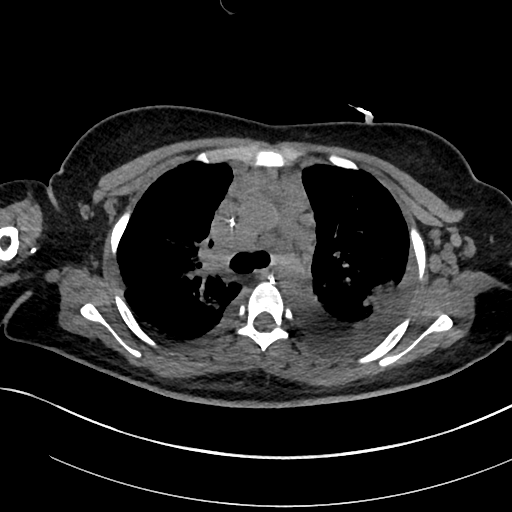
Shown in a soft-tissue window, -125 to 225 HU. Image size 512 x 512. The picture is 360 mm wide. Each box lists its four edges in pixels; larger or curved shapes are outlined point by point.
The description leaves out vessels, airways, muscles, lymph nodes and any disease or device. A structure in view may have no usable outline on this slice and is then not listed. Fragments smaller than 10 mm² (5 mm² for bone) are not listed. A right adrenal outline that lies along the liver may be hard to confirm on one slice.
Axial CT image, 15-year-old girl.
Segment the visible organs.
Right lung: outline (187, 162) (225, 164) (233, 177) (213, 212) (208, 233) (200, 241) (193, 242) (196, 248) (196, 253) (190, 258) (193, 267) (182, 275) (190, 280) (200, 280) (198, 299) (216, 310) (219, 303) (204, 293) (209, 278) (219, 278) (226, 286) (237, 284) (239, 290) (225, 306) (219, 320) (204, 333) (195, 337) (178, 337) (142, 319) (132, 308) (125, 295) (128, 286) (120, 271) (117, 252) (134, 209) (146, 191) (163, 174)
Thymus: outline (289, 172) (295, 172) (301, 178) (301, 187) (299, 190) (289, 196) (266, 193) (252, 197) (237, 197) (230, 193) (230, 189) (234, 180) (243, 174) (254, 174) (263, 178) (274, 179)
Vertebral canal: outline (264, 312) (267, 312) (273, 320) (273, 326) (268, 331) (260, 331) (254, 325) (254, 320) (256, 317)
Esophagus: outline (273, 269) (280, 274) (281, 281) (278, 285) (268, 282) (264, 277) (266, 271)
Left lung: outline (316, 164) (370, 174) (391, 195) (407, 227) (409, 246) (401, 277) (398, 281) (390, 278) (374, 285) (361, 302) (368, 310) (352, 321) (330, 313) (314, 290) (312, 259) (317, 243) (316, 220) (302, 182) (302, 173) with a hole (347, 275) (351, 279) (349, 285) (343, 281)
Bone: outline (3, 227) (15, 228) (17, 230) (18, 235) (18, 247) (15, 254) (8, 260) (1, 259) (0, 253) (0, 234) (1, 228); outline (89, 303) (97, 310) (104, 321) (120, 340) (129, 348) (136, 350) (140, 354) (138, 356) (131, 353) (105, 325) (99, 321) (89, 319) (81, 313) (80, 310) (86, 304); outline (125, 215) (127, 215) (128, 217) (127, 222) (114, 251) (112, 249) (111, 235) (115, 225); outline (116, 297) (118, 297) (124, 303) (138, 327) (153, 342) (152, 344) (139, 337) (128, 326) (118, 309); outline (250, 144) (255, 144) (257, 146) (257, 150) (247, 159) (228, 158) (212, 162) (203, 161) (197, 158) (202, 153) (229, 148) (245, 148); outline (263, 283) (269, 283) (272, 285) (279, 294) (282, 305) (281, 321) (278, 324) (268, 311) (263, 310) (256, 315) (251, 324) (253, 328) (260, 333) (270, 333) (274, 329) (279, 328) (287, 334) (287, 336) (284, 338) (279, 337) (274, 340) (263, 350) (261, 346) (250, 336) (239, 333) (239, 330) (248, 324) (248, 305) (250, 298) (254, 290); left=240, top=306, right=244, bottom=315; outline (285, 150) (292, 150) (296, 152) (297, 155) (293, 159) (281, 165) (264, 165) (257, 163) (257, 157) (260, 152) (270, 151) (277, 153); left=286, top=309, right=291, bottom=318; left=331, top=157, right=355, bottom=167; outline (406, 321) (407, 325) (404, 332) (389, 350) (375, 359) (363, 362) (361, 361) (362, 358) (370, 354) (394, 329); outline (443, 314) (446, 315) (452, 322) (451, 326) (448, 329) (440, 331) (434, 330) (427, 333) (396, 360) (386, 365) (380, 364) (380, 361) (382, 359) (397, 355) (405, 351); outline (413, 230) (419, 236) (424, 249) (425, 264) (421, 276) (411, 237) (411, 233)
Body surface (skin): outline (155, 104) (214, 110) (270, 125) (342, 120) (356, 124) (413, 125) (442, 136) (461, 153) (481, 181) (510, 197) (510, 342) (448, 377) (410, 389) (353, 401) (254, 409) (165, 397) (53, 351) (15, 341) (2, 333) (1, 183) (48, 179) (78, 139) (95, 124) (124, 110)